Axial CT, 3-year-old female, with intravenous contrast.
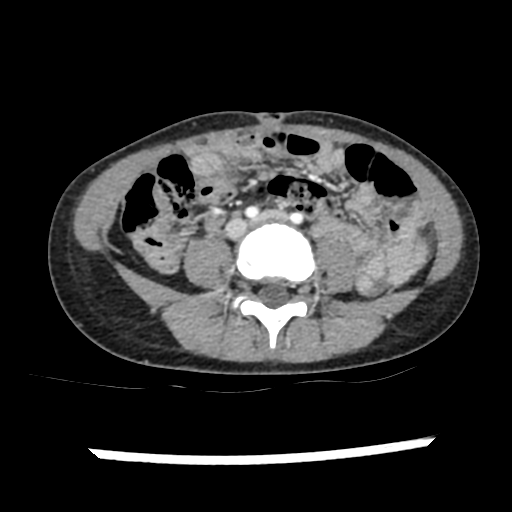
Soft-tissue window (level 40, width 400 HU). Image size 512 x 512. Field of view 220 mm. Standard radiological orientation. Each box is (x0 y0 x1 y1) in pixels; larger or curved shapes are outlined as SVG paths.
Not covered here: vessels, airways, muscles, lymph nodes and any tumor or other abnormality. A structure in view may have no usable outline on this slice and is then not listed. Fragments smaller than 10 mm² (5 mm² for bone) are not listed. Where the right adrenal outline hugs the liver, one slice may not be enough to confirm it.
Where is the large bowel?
Outline M173 152H180L188 161L197 196L191 215L181 229L179 266L175 272L167 274L154 269L140 255L123 232L120 217L122 198L130 184L157 159Z; outline M273 172L298 174L325 186L333 195V208L330 215L325 220L310 225L289 202L266 194L255 195L253 192L254 188L263 183Z.
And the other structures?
- Small bowel: outline M268 129L289 130L331 145L367 142L407 171L429 210V218L421 233L431 248L404 282L373 295H364L355 286L356 258L348 244L332 235L319 239L313 237L311 227L331 218L368 230L364 219L346 207L359 187L343 172L316 173L290 159L263 153L257 162L236 164V192L231 200L224 204L199 202L196 174L185 150Z
- Bone: outline M273 224L293 229L307 241L314 269L305 279L292 281L275 275H265L254 279L246 277L239 270L237 260L240 245L245 237L258 228Z; outline M246 300L260 302L270 309H277L288 303L301 301L306 305L307 309L304 316L293 315L287 320L279 329L276 335L275 346L272 348L270 347L269 332L262 322L253 314L242 313L240 306Z
- Body surface (skin): outline M221 111H326L343 114L397 136L438 165L465 197L478 235L475 283L456 320L433 341L402 357L364 367L305 375H224L153 367L118 357L84 335L60 304L49 271V232L64 191L81 172L108 154L176 122Z